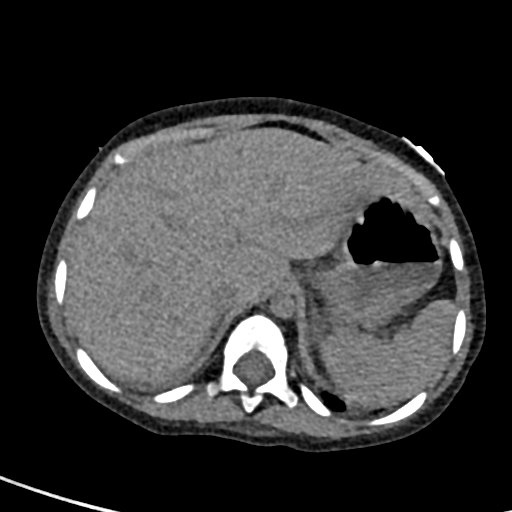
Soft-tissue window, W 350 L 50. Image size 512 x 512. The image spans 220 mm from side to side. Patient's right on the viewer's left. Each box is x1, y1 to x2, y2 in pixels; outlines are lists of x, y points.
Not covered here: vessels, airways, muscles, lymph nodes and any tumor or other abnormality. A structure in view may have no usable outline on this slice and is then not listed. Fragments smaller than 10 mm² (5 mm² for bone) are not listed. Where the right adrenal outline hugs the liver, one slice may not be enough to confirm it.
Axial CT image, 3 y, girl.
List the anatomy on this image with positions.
Liver: outline [255, 129, 283, 130, 336, 148, 388, 170, 407, 185, 361, 197, 343, 233, 326, 253, 292, 260, 281, 280, 271, 288, 226, 309, 216, 320, 201, 353, 185, 370, 155, 381, 118, 379, 89, 354, 74, 333, 67, 312, 70, 256, 94, 204, 116, 176, 145, 158, 202, 146]. Vertebral canal at x1=235 y1=352 x2=273 y2=385. Stomach: outline [393, 192, 413, 204, 429, 223, 439, 247, 441, 271, 437, 282, 390, 325, 379, 330, 360, 329, 338, 321, 327, 312, 316, 289, 315, 275, 340, 263, 346, 233, 361, 201, 372, 195]. Spleen: outline [442, 299, 451, 300, 457, 312, 449, 354, 432, 383, 401, 401, 369, 404, 350, 397, 332, 380, 320, 355, 320, 344, 325, 335, 346, 330, 389, 340, 405, 330, 424, 307]. Left lung: x1=327 y1=398 x2=342 y2=408. Bone at x1=55 y1=261 x2=66 y2=301; x1=77 y1=189 x2=94 y2=217; outline [79, 350, 83, 351, 87, 355, 101, 374, 117, 389, 116, 390, 110, 389, 99, 384, 85, 371, 78, 359]; x1=155 y1=385 x2=191 y2=402; outline [254, 316, 268, 319, 279, 330, 286, 353, 285, 383, 297, 398, 292, 407, 289, 407, 284, 400, 270, 391, 257, 391, 260, 386, 275, 376, 276, 371, 270, 358, 256, 346, 240, 355, 231, 368, 231, 372, 246, 388, 244, 390, 219, 388, 213, 395, 208, 395, 207, 386, 209, 384, 217, 387, 220, 384, 224, 372, 225, 349, 231, 335, 243, 321]; x1=243 y1=396 x2=260 y2=411; x1=302 y1=387 x2=329 y2=415; outline [421, 393, 425, 394, 422, 403, 417, 409, 410, 414, 391, 422, 377, 424, 373, 423, 374, 421, 384, 418, 397, 411]; x1=450 y1=240 x2=462 y2=269; x1=453 y1=311 x2=465 y2=352. Body surface (skin): outline [242, 96, 288, 98, 347, 114, 416, 144, 444, 174, 467, 220, 477, 249, 485, 293, 485, 330, 479, 352, 460, 389, 448, 406, 420, 430, 388, 443, 323, 453, 253, 445, 210, 436, 163, 435, 132, 423, 93, 399, 72, 380, 52, 352, 38, 316, 38, 269, 54, 217, 82, 170, 112, 136, 142, 116, 181, 104].